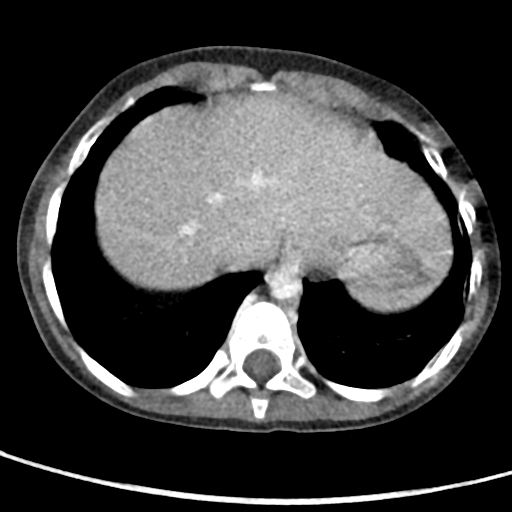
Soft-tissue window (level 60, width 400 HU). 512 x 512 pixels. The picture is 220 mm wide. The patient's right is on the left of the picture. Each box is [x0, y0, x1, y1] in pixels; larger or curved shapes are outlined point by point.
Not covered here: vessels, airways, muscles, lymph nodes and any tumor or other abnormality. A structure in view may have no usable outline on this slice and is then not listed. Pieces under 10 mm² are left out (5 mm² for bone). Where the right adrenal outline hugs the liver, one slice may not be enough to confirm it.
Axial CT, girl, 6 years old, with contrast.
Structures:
| Label | Position |
|---|---|
| Right lung | outline 175,94 184,97 165,103 134,123 107,154 97,173 88,211 85,245 101,291 117,316 135,326 170,315 216,280 236,274 251,274 258,277 258,281 240,301 225,336 198,373 174,385 144,387 121,379 78,341 66,320 56,286 52,249 64,194 96,141 113,122 141,103 154,96 |
| Liver | outline 241,94 281,96 288,107 308,123 342,140 383,154 414,171 440,204 449,225 451,253 442,278 430,276 414,253 392,237 350,242 324,254 306,246 283,246 265,261 248,265 223,264 205,279 182,287 151,287 122,273 104,251 97,226 98,187 109,159 137,125 162,110 174,106 204,105 |
| Spinal canal | outline 255,350 266,350 270,352 277,360 277,369 275,373 268,379 254,379 248,375 244,368 244,361 246,357 248,354 |
| Esophagus | [281, 248, 312, 263] |
| Heart | outline 291,102 313,104 357,118 365,122 371,128 377,138 377,143 374,146 366,146 336,135 297,113 290,107 289,104 |
| Left lung | outline 454,226 469,250 469,264 461,287 461,311 448,337 423,366 402,381 377,387 347,385 322,374 308,356 298,331 302,306 307,307 325,340 332,346 347,340 378,349 405,343 436,307 434,299 452,275 456,258; outline 382,125 390,126 402,132 415,145 415,147 425,159 427,165 434,174 433,178 427,176 416,167 407,157 405,157 384,142 379,133 379,128; [442, 192, 454, 219] |
| Stomach | outline 370,242 388,242 404,248 413,257 419,268 418,281 399,288 364,289 342,281 327,266 326,255 329,252 |
| Spleen | outline 430,280 436,280 436,285 423,299 413,305 398,310 379,310 369,307 358,301 346,287 349,286 359,290 374,292 394,291 |
| Bones | [43, 263, 62, 322]; [46, 187, 61, 242]; outline 98,122 102,123 101,130 89,147 85,156 80,161 80,163 76,165 71,172 69,172 70,162 75,150 86,133; outline 80,351 84,352 92,360 123,383 130,390 131,394 125,395 120,393 99,379 88,368 82,358; outline 258,302 273,304 285,314 294,345 291,365 294,367 303,356 304,362 296,371 313,387 314,393 303,397 286,389 268,388 266,384 282,368 279,357 264,347 249,352 242,363 242,370 255,383 254,387 237,384 220,397 210,391 210,381 187,394 172,391 200,374 219,350 225,353 230,362 232,360 229,339 234,323 245,308; [252, 83, 274, 90]; [252, 399, 267, 417]; outline 328,382 351,388 380,390 383,391 383,394 380,398 374,401 352,400 336,391 329,385; outline 460,329 462,329 459,332 461,341 450,359 433,375 427,377 416,385 413,385 414,381 422,371 426,367 430,368 435,363 442,350; [424, 145, 446, 177]; [459, 192, 474, 232]; [470, 258, 482, 293] |
| Skin surface | outline 216,45 308,52 360,68 395,84 434,116 475,175 489,205 498,237 501,281 497,305 483,338 462,370 437,396 411,413 371,427 321,433 246,433 153,421 118,409 87,391 61,368 40,337 22,290 17,265 20,213 40,165 87,103 122,71 162,54 |